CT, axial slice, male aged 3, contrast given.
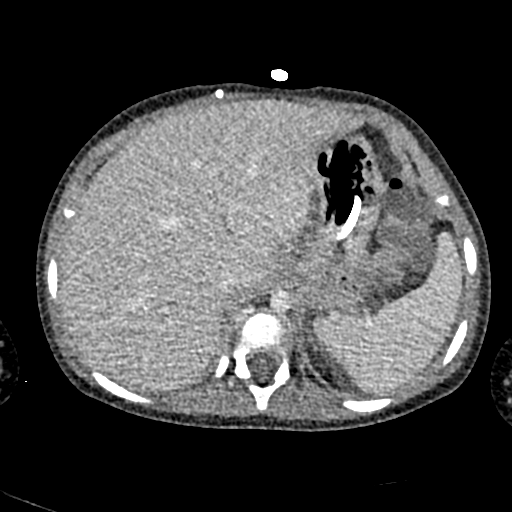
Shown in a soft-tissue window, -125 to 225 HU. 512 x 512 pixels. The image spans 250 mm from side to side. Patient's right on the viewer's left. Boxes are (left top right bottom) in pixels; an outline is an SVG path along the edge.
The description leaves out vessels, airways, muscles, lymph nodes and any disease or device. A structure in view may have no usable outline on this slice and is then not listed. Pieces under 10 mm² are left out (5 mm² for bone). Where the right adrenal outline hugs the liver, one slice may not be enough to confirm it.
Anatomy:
The spinal canal is at (247 349 277 376). Liver: outline M239 101H279L316 106L350 114L364 122L326 140L313 153L303 228L297 238L279 248L269 273L262 281L236 291L224 301L215 348L203 375L191 385L169 389L141 387L116 380L83 354L64 315L60 264L76 207L102 167L142 131L186 112Z. Spleen: outline M442 232H447L453 240L461 272L459 298L451 325L437 351L415 374L389 389L367 393L323 344L312 328V321L324 315L370 318L384 306L419 288L432 270L437 238Z. Stomach: outline M346 134H358L368 142L380 174L382 201L366 248L367 300L354 307L324 310L314 307L300 286L288 276L287 263L310 247L316 232L320 197L312 174L314 155L325 143Z. Large intestine at outline M392 175L409 181L417 193L432 205L435 217L429 226V232L434 255L425 271H408L396 284L378 289L370 280V260L380 249L375 234L384 212V184Z. Left adrenal gland at (298 308 304 341). The bones are at (48 262 57 294); (65 210 73 216); outline M97 373L143 399L141 401H135L111 392L98 382L95 377V374Z; (216 357 227 375); outline M257 314H267L272 316L277 321L279 328L272 343L252 347L247 352L245 355V363L249 375L247 377H240L236 373V359L234 354L243 342L244 326L250 318Z; outline M283 363L287 365L289 374L288 377L273 390L267 400L265 407L261 409L258 406L256 399L251 391V387L256 386L260 388H265L271 386L275 381V375L278 369Z; (345 399 388 411); (439 196 446 203); (445 323 466 361); (464 240 475 271). Skin surface at (1 327 19 401); outline M220 82H245L271 88L329 86L363 92L404 112L431 139L473 207L489 257L491 301L485 350L475 368L458 387L400 417L352 429H212L156 421L117 409L83 393L64 374L46 339L36 297V252L40 230L64 171L92 135L129 106L176 88Z; (488 340 510 421).